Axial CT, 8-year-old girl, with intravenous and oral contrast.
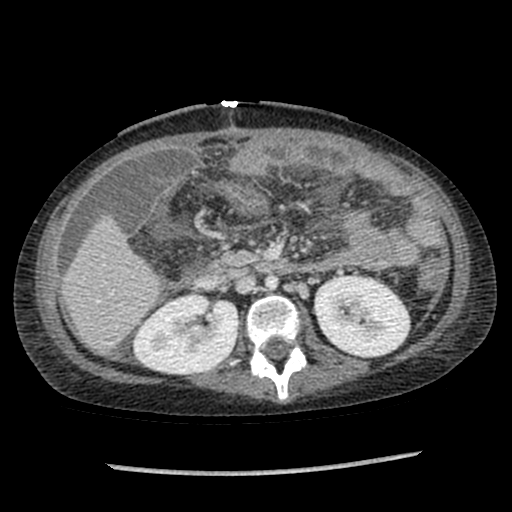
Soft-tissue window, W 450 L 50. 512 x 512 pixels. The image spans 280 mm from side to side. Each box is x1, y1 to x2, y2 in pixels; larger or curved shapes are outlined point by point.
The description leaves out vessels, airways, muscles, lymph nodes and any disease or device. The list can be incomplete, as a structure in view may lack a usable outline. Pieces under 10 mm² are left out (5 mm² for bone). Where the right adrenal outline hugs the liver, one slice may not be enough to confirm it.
Structures:
| Structure | Location |
|---|---|
| Liver | outline [105, 212, 113, 216, 129, 245, 158, 276, 161, 290, 155, 304, 125, 338, 108, 353, 98, 354, 78, 333, 64, 302, 61, 286, 86, 233]; 26.3 cm² |
| Pancreas | x1=221 y1=249 x2=257 y2=265; 1.4 cm² |
| Duodenum | outline [258, 262, 267, 262, 274, 265, 319, 262, 323, 266, 323, 270, 320, 273, 301, 275, 288, 275, 273, 272, 255, 273, 238, 277, 216, 289, 205, 292, 196, 291, 192, 286, 192, 278, 196, 271, 201, 267, 218, 263, 230, 268, 239, 268]; 5.7 cm² |
| Right kidney | outline [185, 295, 202, 295, 210, 306, 217, 300, 226, 300, 235, 307, 238, 331, 233, 348, 222, 362, 201, 373, 172, 374, 147, 367, 134, 355, 132, 343, 136, 331, 158, 308]; 19.8 cm² |
| Left kidney | outline [341, 276, 376, 280, 404, 305, 409, 315, 410, 329, 393, 351, 374, 357, 352, 355, 325, 335, 315, 313, 316, 293, 325, 282]; 18.1 cm² |
| Bones | x1=247 y1=295 x2=297 y2=346; outline [295, 348, 298, 348, 304, 356, 305, 365, 299, 370, 291, 373, 287, 382, 287, 396, 281, 399, 278, 396, 278, 391, 275, 383, 270, 378, 266, 376, 259, 377, 256, 374, 255, 375, 252, 373, 251, 360, 254, 353, 257, 351, 266, 359, 268, 363, 274, 367, 276, 373, 281, 375, 283, 373, 286, 363, 290, 358, 291, 352] |
| Skin surface | outline [255, 101, 299, 104, 340, 114, 405, 144, 450, 179, 477, 216, 493, 259, 496, 303, 486, 336, 463, 361, 428, 385, 396, 397, 337, 409, 262, 417, 179, 417, 109, 409, 62, 395, 31, 362, 21, 343, 14, 317, 16, 265, 24, 239, 42, 205, 78, 163, 137, 122, 196, 104] |